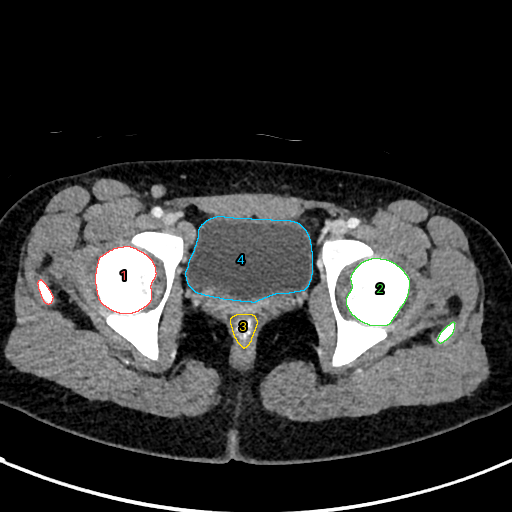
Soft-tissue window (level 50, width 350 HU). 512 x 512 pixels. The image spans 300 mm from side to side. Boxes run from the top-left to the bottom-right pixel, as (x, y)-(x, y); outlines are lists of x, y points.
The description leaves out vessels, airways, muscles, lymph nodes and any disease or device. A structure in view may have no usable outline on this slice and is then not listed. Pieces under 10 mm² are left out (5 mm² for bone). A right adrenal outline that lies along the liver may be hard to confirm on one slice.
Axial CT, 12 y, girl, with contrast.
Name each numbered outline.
1: right femoral head
2: left femoral head
3: rectum
4: urinary bladder
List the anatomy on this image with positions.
- Urinary bladder: outline (216, 216) (299, 223) (306, 230) (311, 244) (312, 274) (308, 286) (304, 290) (276, 293) (255, 302) (195, 292) (187, 283) (185, 271) (199, 227)
- Rectum: (230, 314)-(257, 348)
- Right femoral head: (37, 279)-(53, 304); outline (123, 246) (136, 248) (146, 254) (152, 260) (156, 272) (150, 286) (150, 302) (132, 313) (119, 313) (103, 305) (98, 299) (95, 284) (99, 257) (113, 248)
- Left femoral head: outline (371, 258) (386, 259) (395, 263) (409, 279) (407, 297) (387, 325) (364, 323) (352, 315) (346, 305) (346, 297) (352, 287) (350, 280) (352, 272) (361, 262); (436, 321)-(455, 343)
- Other bones: outline (143, 232) (167, 233) (180, 237) (183, 242) (182, 257) (174, 270) (172, 285) (157, 324) (158, 353) (156, 359) (145, 356) (106, 321) (107, 317) (115, 312) (119, 314) (132, 314) (139, 311) (147, 313) (155, 309) (164, 296) (167, 280) (163, 261) (132, 242) (135, 235); outline (339, 239) (359, 241) (368, 246) (373, 253) (369, 257) (360, 258) (345, 265) (339, 272) (334, 288) (335, 304) (338, 311) (347, 321) (355, 321) (369, 326) (381, 326) (385, 330) (386, 336) (349, 363) (335, 366) (332, 359) (337, 345) (337, 322) (331, 305) (322, 250) (327, 241)
- Outer skin contour: outline (188, 158) (269, 160) (378, 176) (415, 188) (478, 221) (495, 237) (511, 260) (510, 409) (417, 443) (370, 455) (320, 463) (253, 465) (240, 462) (194, 463) (133, 453) (77, 437) (1, 407) (1, 214) (35, 187) (57, 178) (119, 162)